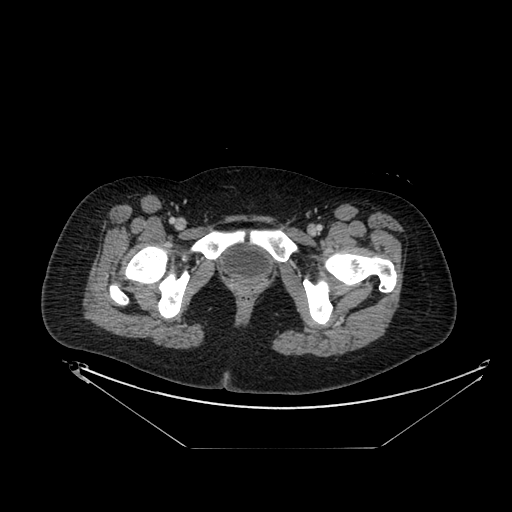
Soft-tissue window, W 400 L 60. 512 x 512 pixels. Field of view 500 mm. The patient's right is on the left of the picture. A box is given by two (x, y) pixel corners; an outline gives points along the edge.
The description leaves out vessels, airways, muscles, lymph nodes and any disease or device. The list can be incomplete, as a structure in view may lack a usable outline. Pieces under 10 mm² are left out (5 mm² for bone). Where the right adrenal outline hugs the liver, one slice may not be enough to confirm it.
CT, axial slice, 16 y, girl, with intravenous and oral contrast.
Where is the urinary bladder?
Outline (235, 244) (252, 244) (263, 248) (269, 255) (272, 262) (272, 267) (269, 274) (262, 279) (249, 279) (232, 277) (228, 275) (220, 266) (220, 256) (227, 248).
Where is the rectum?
Outline (243, 294) (250, 295) (254, 299) (249, 320) (244, 325) (236, 322) (236, 300) (238, 296).
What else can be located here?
- Right proximal femur: outline (111, 285) (115, 285) (127, 296) (129, 300) (125, 305) (115, 301) (112, 298) (109, 289); outline (148, 247) (158, 248) (165, 253) (166, 261) (162, 275) (157, 280) (151, 283) (138, 281) (127, 277) (126, 267) (130, 260) (140, 251)
- Uterus and cervix: outline (230, 279) (263, 281) (265, 282) (265, 286) (257, 292) (236, 291) (229, 286) (227, 281)
- Left proximal femur: outline (336, 255) (357, 255) (371, 259) (384, 259) (390, 261) (393, 264) (393, 269) (396, 273) (396, 280) (392, 290) (389, 292) (383, 292) (379, 289) (381, 281) (380, 277) (376, 273) (372, 273) (352, 284) (342, 281) (332, 274) (325, 266) (326, 261)
- Other bones: outline (184, 272) (188, 274) (189, 279) (184, 290) (184, 294) (182, 296) (180, 310) (172, 317) (164, 317) (160, 313) (158, 308) (158, 303) (161, 299) (161, 291) (159, 285) (170, 274) (173, 274) (175, 279) (177, 280); outline (238, 231) (242, 231) (244, 233) (243, 240) (236, 241) (226, 246) (220, 254) (214, 259) (208, 259) (201, 251) (194, 250) (192, 248) (198, 240) (212, 232) (230, 234); outline (252, 231) (280, 231) (285, 234) (294, 243) (296, 247) (290, 253) (285, 261) (279, 261) (264, 247) (251, 241) (250, 233); outline (306, 279) (313, 285) (316, 285) (321, 281) (327, 284) (328, 299) (332, 306) (332, 310) (328, 320) (324, 324) (318, 323) (310, 315) (307, 296) (303, 286) (303, 282)
- Outer skin contour: outline (223, 166) (278, 168) (333, 186) (389, 192) (411, 203) (435, 233) (451, 275) (457, 311) (448, 336) (432, 349) (370, 379) (334, 391) (303, 396) (185, 387) (101, 355) (76, 351) (54, 339) (42, 319) (42, 284) (56, 241) (80, 201) (97, 187) (120, 178) (156, 176) (184, 180)